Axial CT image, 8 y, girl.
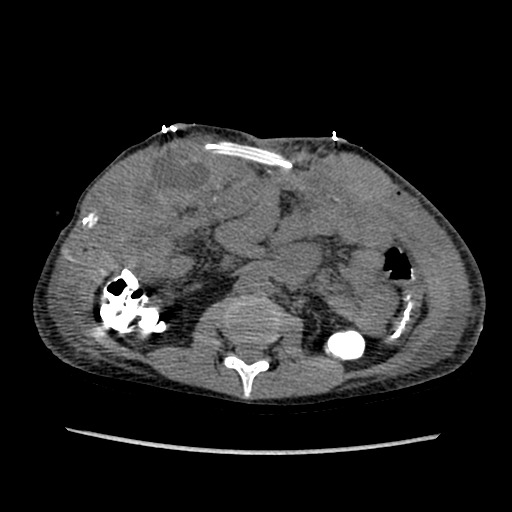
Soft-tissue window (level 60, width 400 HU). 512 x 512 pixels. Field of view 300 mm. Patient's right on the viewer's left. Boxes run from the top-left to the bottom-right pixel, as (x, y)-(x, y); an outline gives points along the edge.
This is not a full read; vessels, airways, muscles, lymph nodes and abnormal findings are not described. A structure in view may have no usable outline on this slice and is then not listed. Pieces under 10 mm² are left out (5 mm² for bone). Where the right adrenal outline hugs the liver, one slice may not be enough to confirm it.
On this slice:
Large intestine: outline (115, 275) (121, 276) (132, 289) (143, 288) (148, 292) (149, 302) (161, 311) (167, 320) (168, 328) (166, 331) (133, 335) (120, 334) (109, 330) (102, 323) (98, 314) (103, 298) (102, 289) (106, 281); outline (344, 330) (354, 330) (361, 335) (365, 344) (365, 350) (362, 356) (350, 361) (342, 361) (332, 357) (324, 350) (323, 346) (327, 337) (335, 332); outline (392, 244) (397, 244) (404, 248) (411, 257) (422, 289) (422, 306) (419, 316) (401, 346) (397, 349) (390, 349) (384, 343) (388, 330) (403, 302) (401, 291) (382, 269) (384, 250). The small intestine is at outline (285, 171) (315, 174) (335, 184) (367, 205) (393, 233) (394, 239) (381, 251) (380, 269) (398, 292) (400, 302) (381, 338) (369, 335) (328, 311) (312, 285) (286, 281) (276, 270) (272, 259) (247, 259) (230, 252) (214, 239) (212, 226) (191, 231) (175, 245) (178, 251) (195, 258) (195, 264) (186, 274) (160, 283) (149, 283) (138, 277) (144, 252) (159, 232) (223, 188). Duodenum: outline (253, 261) (268, 261) (271, 263) (271, 267) (268, 270) (260, 268) (240, 274) (234, 273) (236, 269). Spinal canal: outline (241, 344) (258, 345) (263, 349) (264, 354) (260, 359) (250, 364) (247, 363) (239, 357) (235, 351) (236, 348). The bones are at outline (229, 356) (236, 357) (246, 365) (251, 365) (258, 361) (266, 361) (268, 363) (268, 367) (265, 370) (258, 372) (253, 377) (248, 395) (245, 394) (244, 382) (239, 372) (235, 368) (228, 367) (225, 364) (225, 360). Skin surface: outline (185, 124) (230, 128) (267, 139) (284, 136) (341, 138) (360, 146) (404, 178) (457, 231) (473, 255) (483, 281) (485, 317) (477, 342) (465, 362) (444, 377) (398, 391) (301, 407) (268, 407) (108, 379) (85, 373) (61, 361) (42, 340) (32, 311) (38, 278) (58, 235) (88, 185) (118, 156) (160, 130) (176, 130).